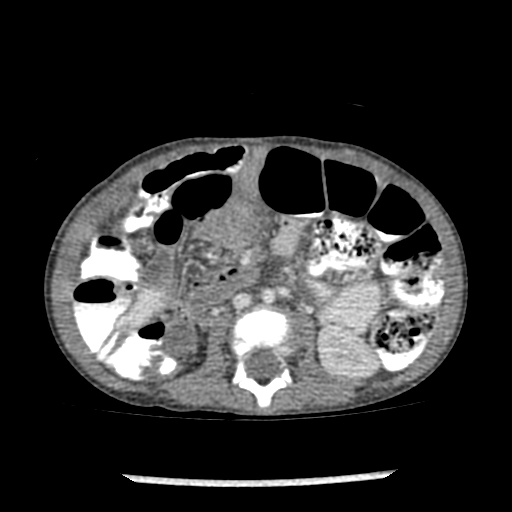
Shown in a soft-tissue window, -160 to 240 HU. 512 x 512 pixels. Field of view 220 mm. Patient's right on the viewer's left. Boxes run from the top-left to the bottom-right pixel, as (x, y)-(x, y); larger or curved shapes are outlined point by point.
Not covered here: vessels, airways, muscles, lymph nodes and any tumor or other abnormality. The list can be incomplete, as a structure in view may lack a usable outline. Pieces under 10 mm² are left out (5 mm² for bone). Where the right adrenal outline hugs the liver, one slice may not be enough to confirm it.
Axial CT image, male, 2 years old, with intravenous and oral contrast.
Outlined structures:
Large intestine at outline (240, 143) (245, 144) (249, 152) (238, 169) (186, 177) (168, 193) (168, 207) (154, 218) (147, 230) (135, 233) (129, 241) (141, 267) (142, 280) (130, 309) (115, 325) (118, 328) (136, 328) (163, 316) (166, 321) (163, 347) (178, 360) (180, 373) (162, 381) (142, 382) (103, 364) (84, 342) (72, 308) (72, 287) (86, 243) (98, 229) (113, 227) (118, 222) (134, 201) (138, 181) (151, 169) (188, 152); outline (278, 143) (352, 162) (398, 184) (416, 198) (435, 226) (445, 258) (443, 305) (425, 348) (406, 369) (394, 373) (386, 370) (370, 343) (370, 329) (383, 296) (378, 268) (372, 278) (341, 283) (308, 275) (304, 270) (304, 252) (310, 227) (316, 218) (274, 216) (255, 196) (251, 178) (256, 157). The liver is at (114, 192)-(133, 213). The small intestine is at outline (252, 145) (262, 147) (253, 160) (249, 176) (249, 188) (261, 208) (272, 218) (310, 221) (302, 252) (303, 273) (333, 286) (376, 280) (381, 296) (367, 332) (362, 336) (355, 328) (332, 320) (320, 326) (313, 303) (291, 285) (250, 285) (209, 312) (207, 331) (195, 363) (183, 370) (178, 356) (165, 346) (168, 321) (164, 314) (137, 325) (118, 324) (132, 310) (144, 282) (144, 268) (132, 248) (132, 239) (149, 232) (156, 218) (170, 208) (170, 194) (176, 187) (193, 176) (238, 171) (248, 160). Spinal canal at (247, 352)-(279, 378). Left kidney at outline (328, 324) (335, 324) (354, 331) (377, 357) (379, 361) (377, 372) (368, 378) (351, 379) (343, 378) (327, 371) (320, 363) (317, 340) (319, 331). Bones at (233, 309)-(287, 355); outline (240, 362) (243, 365) (245, 376) (247, 378) (252, 379) (262, 387) (269, 384) (275, 378) (280, 377) (285, 370) (287, 370) (288, 372) (290, 381) (287, 382) (284, 387) (277, 389) (271, 395) (269, 403) (267, 405) (261, 406) (258, 403) (257, 397) (251, 391) (240, 387) (239, 384) (236, 382) (235, 383) (233, 380) (238, 368) (238, 364). The skin surface is at outline (252, 138) (335, 142) (372, 152) (392, 162) (418, 182) (449, 217) (461, 243) (467, 270) (465, 314) (457, 338) (445, 358) (408, 391) (373, 405) (305, 419) (254, 419) (222, 413) (186, 413) (138, 407) (119, 401) (87, 381) (64, 356) (46, 313) (44, 274) (56, 233) (76, 203) (119, 166) (158, 146) (184, 140) (231, 143).